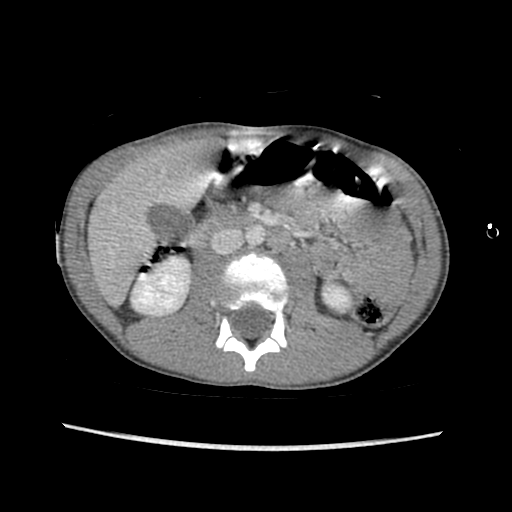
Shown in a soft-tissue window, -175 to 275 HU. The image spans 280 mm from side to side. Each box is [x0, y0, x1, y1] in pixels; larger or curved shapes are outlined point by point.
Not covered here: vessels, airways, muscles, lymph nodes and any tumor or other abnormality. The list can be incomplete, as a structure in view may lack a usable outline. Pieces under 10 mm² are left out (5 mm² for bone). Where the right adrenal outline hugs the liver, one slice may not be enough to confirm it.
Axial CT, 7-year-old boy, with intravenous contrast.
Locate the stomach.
Outline 281,138 295,138 309,149 311,164 306,176 296,185 267,197 238,204 222,203 216,194 218,187 253,161 271,142.
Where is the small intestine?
Outline 308,180 329,197 350,206 374,213 399,211 410,234 413,269 397,309 391,311 375,295 355,290 341,278 324,277 314,271 310,244 326,242 342,254 351,249 349,238 336,225 304,229 295,218 263,203.
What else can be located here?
- Liver: outline 209,137 221,137 223,144 207,186 190,209 168,201 154,201 147,207 145,216 154,242 135,273 122,304 112,309 98,290 88,254 88,223 97,197 117,173 140,156 169,145; outline 241,137 265,137 265,139 250,149 242,153 236,154 229,149 226,144 226,140
- Gallbladder: outline 156,206 172,206 180,208 187,212 192,219 192,228 190,233 184,239 179,241 169,241 159,236 151,226 149,221 149,211
- Pancreas: outline 221,209 241,211 246,213 251,217 250,225 244,228 217,227 212,221 212,214 215,211
- Duodenum: outline 201,222 208,222 210,224 211,234 206,244 198,248 193,248 189,244 189,238 193,230; outline 274,227 282,227 289,234 289,241 287,245 282,249 272,249 266,243 268,233
- Large intestine: outline 163,242 179,243 185,245 189,250 189,256 186,257 178,253 168,253 144,268 143,266 153,250; outline 224,148 227,149 227,152 231,156 236,157 243,157 258,148 259,150 229,175 222,179 218,179 216,177 215,170; outline 316,137 344,147 387,176 397,189 399,195 397,203 388,211 372,210 339,199 317,186 311,179 314,162 311,142; outline 365,294 373,297 383,304 386,307 389,314 387,320 382,325 376,328 366,327 352,316 352,309 355,301 358,297
- Right kidney: outline 174,255 184,258 188,262 191,271 189,288 181,306 173,312 161,315 145,315 137,312 130,302 135,283 155,263
- Left kidney: outline 326,281 340,284 350,291 353,296 353,304 349,311 344,313 338,313 332,311 325,305 321,297 321,289 322,285
- Bones: outline 278,312 281,314 284,325 283,334 286,345 284,347 280,346 279,351 277,352 267,352 262,354 256,360 255,367 252,371 247,371 244,368 245,362 239,353 234,351 225,351 222,346 218,347 216,345 216,341 220,334 222,321 225,320 230,328 230,336 240,341 250,351 254,350 259,344 271,336; outline 251,253 257,257 265,256 279,266 285,285 283,290 285,302 280,309 266,309 259,302 252,299 240,299 233,304 223,305 223,298 219,291 221,277 227,272 233,261
- Skin surface: outline 197,122 326,128 395,154 422,178 435,200 447,233 447,278 425,321 381,363 351,381 320,389 274,390 204,385 134,363 117,351 83,315 66,287 55,245 66,197 74,180 90,161 111,148 175,126